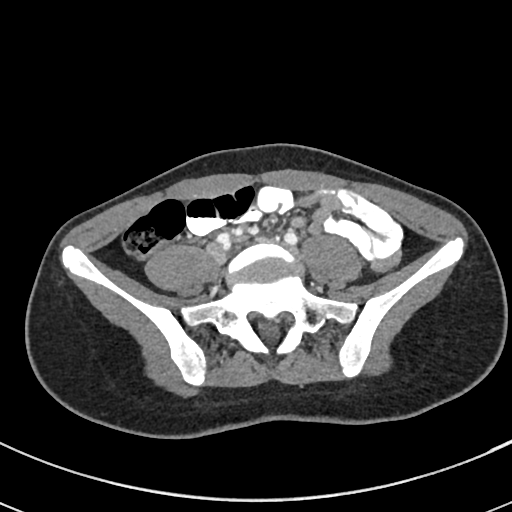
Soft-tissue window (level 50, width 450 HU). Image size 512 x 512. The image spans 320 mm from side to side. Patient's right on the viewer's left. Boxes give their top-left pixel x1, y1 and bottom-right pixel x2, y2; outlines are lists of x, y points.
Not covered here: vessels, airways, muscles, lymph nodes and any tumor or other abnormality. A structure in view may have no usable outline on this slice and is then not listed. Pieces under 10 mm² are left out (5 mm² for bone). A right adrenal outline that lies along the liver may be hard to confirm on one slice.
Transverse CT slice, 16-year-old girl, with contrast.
Outlined structures:
| Label | Position |
|---|---|
| Small intestine | outline [250, 182, 269, 182, 293, 191, 334, 187, 352, 190, 399, 223, 401, 245, 384, 257, 367, 261, 345, 237, 326, 231, 311, 235, 304, 227, 293, 227, 291, 220, 295, 216, 304, 216, 306, 222, 311, 223, 312, 213, 320, 207, 318, 201, 310, 207, 294, 206, 281, 215, 276, 211, 267, 212, 260, 221, 230, 222, 203, 236, 190, 232, 186, 218, 188, 201, 226, 194] with a hole [335, 209, 356, 216, 366, 225, 345, 218, 333, 219, 331, 212] |
| Large intestine | outline [167, 198, 177, 199, 183, 203, 185, 209, 183, 229, 169, 244, 144, 261, 131, 259, 122, 248, 121, 236, 123, 232, 142, 214]; outline [398, 249, 402, 251, 402, 257, 399, 265, 394, 270, 387, 273, 377, 273, 372, 271, 370, 267, 372, 262, 384, 259] |
| Bones | outline [67, 246, 80, 250, 105, 277, 126, 293, 151, 306, 165, 308, 171, 313, 186, 335, 203, 353, 205, 360, 204, 380, 199, 385, 189, 383, 184, 379, 171, 357, 166, 338, 142, 311, 108, 287, 75, 274, 64, 265, 62, 252]; outline [289, 276, 297, 276, 303, 287, 317, 297, 354, 303, 357, 307, 352, 318, 341, 322, 334, 317, 327, 317, 314, 332, 303, 331, 299, 343, 291, 351, 279, 353, 278, 348, 295, 325, 295, 317, 290, 311, 283, 310, 272, 317, 255, 310, 246, 314, 249, 325, 267, 352, 247, 349, 236, 338, 221, 333, 211, 321, 190, 324, 182, 313, 182, 308, 220, 300, 230, 294, 237, 283, 271, 283]; outline [259, 243, 276, 244, 289, 252, 293, 257, 293, 260, 288, 262, 281, 257, 268, 256, 258, 259, 231, 273, 228, 271, 229, 264, 239, 253, 246, 248]; outline [456, 238, 460, 238, 463, 243, 459, 258, 414, 284, 390, 307, 375, 329, 369, 352, 359, 372, 352, 376, 345, 375, 340, 362, 340, 350, 366, 302, 403, 283, 449, 241] |
| Skin surface | outline [276, 143, 310, 146, 371, 166, 447, 198, 474, 220, 493, 252, 510, 304, 510, 329, 491, 370, 458, 397, 404, 419, 359, 425, 271, 421, 184, 439, 158, 439, 123, 433, 85, 419, 58, 402, 32, 369, 26, 351, 24, 325, 38, 268, 60, 228, 81, 212, 197, 156] |